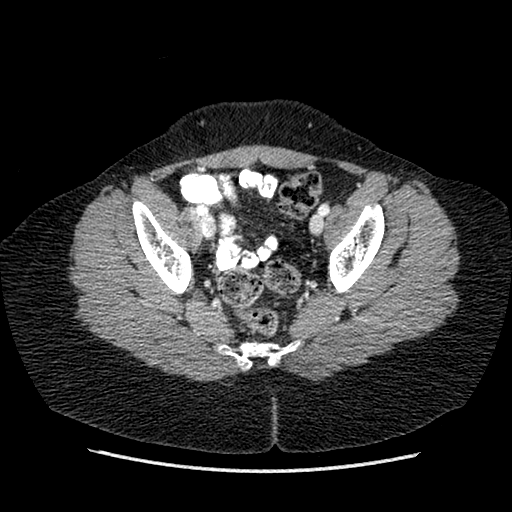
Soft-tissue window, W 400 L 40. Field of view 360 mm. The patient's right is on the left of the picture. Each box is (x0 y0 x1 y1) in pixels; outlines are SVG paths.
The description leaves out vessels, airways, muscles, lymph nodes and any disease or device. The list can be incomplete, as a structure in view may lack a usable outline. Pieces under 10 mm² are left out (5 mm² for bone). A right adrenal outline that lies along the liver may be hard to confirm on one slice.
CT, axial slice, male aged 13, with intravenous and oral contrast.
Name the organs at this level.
Small bowel, rectum and large bowel.
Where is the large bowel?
At (263 258 300 295); (276 170 322 231).
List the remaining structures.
- Small bowel: (179 172 240 207); outline M218 212H225L234 216L236 226L233 233L243 236L242 239L236 241L242 248L248 251H253L270 234H273L277 238V248L265 261L259 262L250 270L238 266L220 270L216 265L215 259L217 241L220 236L217 221Z; (239 169 277 201)
- Rectum: outline M232 268L245 270L262 279L263 288L249 307H264L276 313L277 327L273 335L265 336L250 329L242 319L235 315L233 308L220 297L217 291L218 280L224 272Z
- Bone: outline M137 201L146 206L160 227L190 258V280L186 288L180 293L167 286L146 258L138 238L132 211L134 202Z; outline M298 342V345L293 350L282 354L272 365L268 363L270 358L268 355H260L257 353L249 354L247 356V359L251 362V365L249 367H246L248 364L247 362H244L241 365V361L239 362L233 355L226 353L227 351H231L241 356L243 352L240 347L242 344L245 343H254L257 345L276 344L278 346L277 348L270 346L266 350L268 353H276L281 351L288 345H295Z; outline M367 205L372 209L378 205L382 211L384 230L380 245L361 275L345 291L339 292L330 279V254L351 230Z
- Body surface (skin): outline M266 100H290L310 106L388 152L438 176L475 184L503 203L510 217V294L491 354L470 394L457 408L406 435L374 445L322 453H287L275 449L255 455H212L132 441L58 413L32 379L12 332L1 294V239L35 209L94 178L189 113L215 103Z